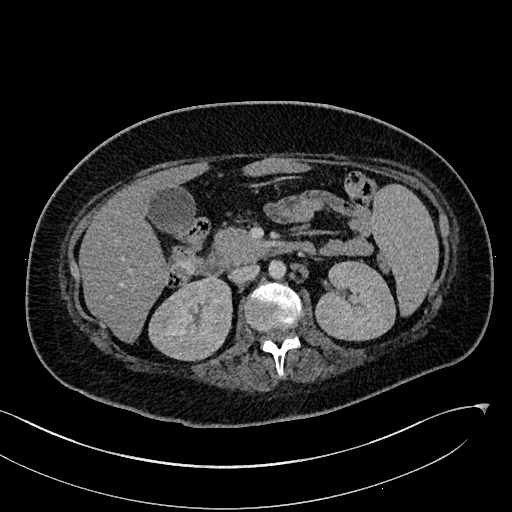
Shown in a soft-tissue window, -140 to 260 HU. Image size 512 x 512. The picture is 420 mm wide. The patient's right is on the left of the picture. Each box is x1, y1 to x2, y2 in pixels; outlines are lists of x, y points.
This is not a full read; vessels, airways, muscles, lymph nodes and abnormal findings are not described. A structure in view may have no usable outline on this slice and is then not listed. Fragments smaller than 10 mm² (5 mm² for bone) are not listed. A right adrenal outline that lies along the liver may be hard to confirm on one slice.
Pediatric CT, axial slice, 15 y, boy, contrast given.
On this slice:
Liver: outline [199, 162, 208, 165, 201, 173, 185, 181, 156, 187, 147, 196, 144, 217, 161, 250, 165, 282, 147, 311, 139, 335, 131, 343, 125, 343, 96, 318, 86, 304, 79, 270, 79, 252, 85, 232, 98, 209, 128, 186, 162, 170]; outline [274, 158, 294, 160, 306, 164, 310, 167, 309, 169, 301, 171, 278, 171, 258, 175, 250, 175, 244, 173, 243, 171, 246, 166, 256, 161]
Gallbladder: outline [164, 186, 177, 186, 184, 189, 192, 197, 195, 204, 194, 218, 192, 222, 186, 228, 176, 233, 161, 231, 153, 224, 147, 215, 149, 196, 156, 189]
Right kidney: outline [207, 277, 218, 278, 230, 288, 232, 315, 228, 332, 210, 356, 189, 361, 174, 359, 151, 343, 147, 331, 150, 319, 157, 308, 179, 288]
Large bowel: outline [200, 216, 206, 217, 210, 222, 210, 228, 204, 239, 201, 250, 203, 259, 199, 266, 200, 275, 196, 275, 179, 287, 169, 288, 166, 286, 165, 258, 170, 253, 170, 248, 172, 246, 183, 244, 181, 241, 171, 237, 171, 235, 182, 232]; outline [350, 170, 358, 170, 362, 172, 367, 177, 373, 179, 378, 185, 370, 202, 366, 207, 361, 207, 354, 204, 344, 187, 344, 176]; outline [379, 250, 383, 254, 389, 265, 391, 270, 389, 273, 384, 273, 378, 267, 377, 256]
Duodenum: outline [210, 253, 215, 257, 228, 262, 231, 265, 230, 267, 226, 271, 217, 276, 205, 275, 202, 273, 200, 267, 204, 259]; outline [289, 241, 292, 241, 296, 245, 293, 251, 277, 253, 267, 257, 268, 252, 273, 247]
Pancreas: outline [223, 227, 241, 229, 248, 233, 253, 239, 271, 242, 271, 246, 263, 258, 247, 265, 235, 265, 216, 256, 212, 251, 214, 236, 217, 231]
Small bowel: outline [307, 189, 325, 190, 354, 206, 371, 210, 371, 234, 366, 239, 373, 247, 373, 251, 369, 256, 312, 255, 296, 249, 297, 244, 294, 240, 308, 240, 318, 248, 329, 238, 345, 242, 356, 235, 346, 224, 348, 218, 333, 209, 321, 208, 315, 211, 308, 221, 286, 224, 276, 223, 265, 215, 262, 208, 265, 202, 277, 202, 284, 196, 296, 195]
Vertebral canal: outline [275, 326, 287, 327, 288, 335, 280, 341, 272, 341, 267, 338, 267, 330]
Left kidney: outline [342, 261, 363, 263, 375, 270, 385, 281, 395, 304, 396, 315, 392, 326, 384, 334, 365, 340, 343, 340, 332, 336, 318, 324, 314, 313, 318, 299, 324, 293, 340, 296, 349, 293, 347, 289, 335, 287, 329, 279, 330, 268]
Spleen: outline [387, 184, 401, 185, 420, 200, 431, 219, 438, 245, 438, 262, 433, 279, 418, 306, 407, 317, 401, 314, 395, 276, 372, 231, 374, 196]
Bone: outline [266, 284, 279, 284, 291, 290, 299, 299, 300, 309, 294, 310, 291, 308, 283, 308, 275, 301, 266, 301, 258, 297, 255, 297, 253, 295, 254, 292, 258, 288]; outline [294, 338, 298, 340, 299, 344, 296, 347, 290, 348, 285, 353, 283, 357, 283, 370, 282, 373, 279, 373, 276, 368, 276, 362, 273, 354, 268, 351, 265, 351, 263, 349, 263, 345, 265, 342, 270, 341, 278, 348, 280, 348, 285, 340]; x1=283 y1=317 x2=292 y2=322
Body surface (skin): outline [251, 100, 314, 102, 372, 116, 419, 139, 455, 170, 479, 208, 493, 259, 493, 300, 478, 344, 456, 363, 346, 407, 302, 419, 246, 427, 191, 427, 153, 419, 97, 401, 67, 387, 39, 359, 26, 322, 26, 271, 30, 245, 50, 196, 88, 153, 137, 122, 190, 106]